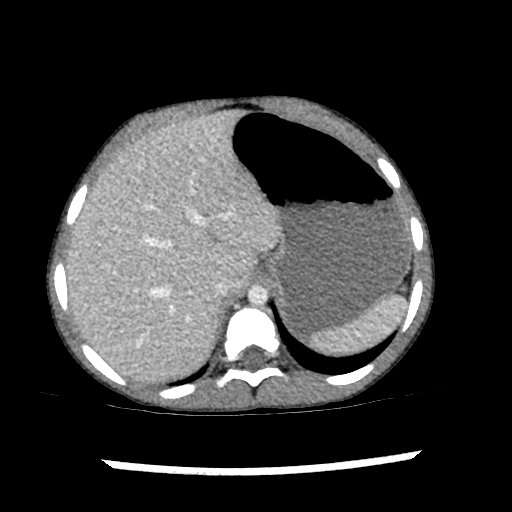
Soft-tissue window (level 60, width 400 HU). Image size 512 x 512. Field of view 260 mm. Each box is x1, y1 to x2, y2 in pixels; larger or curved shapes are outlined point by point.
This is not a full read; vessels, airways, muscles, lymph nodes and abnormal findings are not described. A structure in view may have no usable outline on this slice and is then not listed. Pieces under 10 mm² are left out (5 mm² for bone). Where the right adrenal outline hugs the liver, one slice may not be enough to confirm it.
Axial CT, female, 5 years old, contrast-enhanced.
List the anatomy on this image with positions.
[{"structure": "liver", "location": ["outline [233, 109, 247, 111, 234, 123, 231, 149, 272, 204, 278, 219, 278, 238, 259, 256, 252, 275, 239, 289, 231, 290, 224, 281, 212, 285, 221, 297, 217, 335, 209, 356, 197, 369, 172, 380, 132, 379, 117, 371, 93, 349, 77, 328, 67, 279, 67, 254, 72, 234, 97, 179, 129, 145, 159, 128]"], "area": "100.4 cm²"},
{"structure": "stomach", "location": ["outline [253, 112, 276, 113, 344, 141, 382, 173, 399, 202, 410, 240, 407, 267, 387, 294, 343, 323, 305, 333, 294, 327, 286, 315, 275, 275, 282, 220, 275, 204, 233, 146, 238, 119]"], "area": "62.7 cm²"},
{"structure": "spinal canal", "location": ["x1=243 y1=349 x2=263 y2=371"]},
{"structure": "left lung", "location": ["outline [278, 319, 288, 333, 298, 342, 313, 352, 329, 358, 345, 358, 354, 356, 370, 350, 384, 342, 386, 342, 386, 344, 375, 357, 356, 369, 345, 373, 322, 373, 304, 367, 294, 358, 282, 339, 277, 323]"], "area": "4.4 cm²"},
{"structure": "spleen", "location": ["outline [392, 293, 400, 294, 405, 299, 406, 304, 398, 324, 383, 339, 360, 351, 337, 356, 321, 353, 311, 346, 310, 336, 313, 333, 347, 324]", "x1=399 y1=283 x2=407 y2=293"], "area": "7.9 cm²"},
{"structure": "bones", "location": ["x1=53 y1=264 x2=67 y2=309", "outline [84, 185, 87, 190, 82, 207, 74, 221, 72, 223, 68, 223, 67, 214, 70, 204, 76, 193]", "outline [84, 345, 90, 347, 124, 381, 124, 383, 120, 384, 115, 382, 98, 370, 83, 352, 82, 347]", "x1=160 y1=384 x2=194 y2=398", "outline [267, 367, 277, 368, 282, 375, 271, 375, 265, 377, 257, 385, 254, 386, 249, 384, 245, 380, 238, 378, 232, 378, 221, 386, 217, 383, 230, 369, 241, 371, 244, 370, 253, 373]", "x1=225 y1=308 x2=278 y2=359", "outline [368, 365, 372, 366, 370, 371, 355, 382, 338, 385, 332, 384, 327, 380, 327, 378, 331, 376, 353, 372]", "x1=378 y1=158 x2=399 y2=187", "outline [418, 281, 420, 281, 422, 285, 422, 295, 420, 298, 420, 302, 410, 324, 406, 329, 403, 330, 403, 325, 406, 319, 413, 287]", "x1=410 y1=217 x2=423 y2=249"]},
{"structure": "skin surface", "location": ["outline [256, 96, 292, 96, 327, 106, 358, 124, 390, 156, 421, 208, 431, 241, 434, 285, 427, 319, 411, 346, 386, 373, 361, 393, 343, 401, 298, 409, 220, 413, 168, 411, 131, 401, 87, 373, 70, 354, 54, 324, 47, 296, 46, 270, 64, 205, 100, 146, 136, 114, 189, 100]"]}]